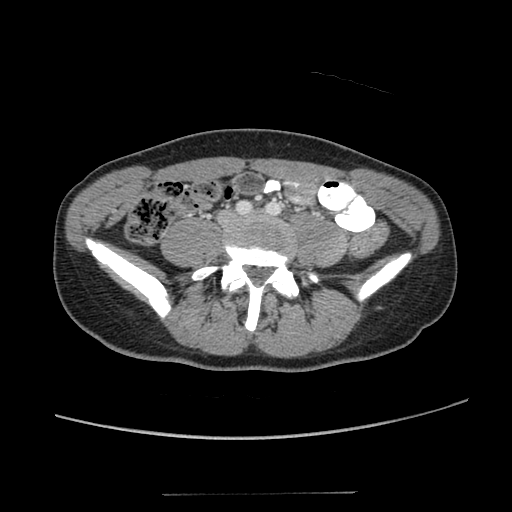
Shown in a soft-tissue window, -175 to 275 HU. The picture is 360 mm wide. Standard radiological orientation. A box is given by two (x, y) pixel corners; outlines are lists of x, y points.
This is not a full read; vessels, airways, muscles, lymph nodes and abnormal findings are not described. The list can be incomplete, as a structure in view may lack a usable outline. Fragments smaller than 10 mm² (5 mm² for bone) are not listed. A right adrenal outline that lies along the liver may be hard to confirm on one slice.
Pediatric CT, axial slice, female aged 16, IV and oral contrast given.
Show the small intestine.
Outline (243, 171) (255, 172) (266, 180) (271, 176) (304, 187) (319, 186) (327, 179) (339, 180) (364, 198) (374, 211) (374, 219) (361, 230) (349, 231) (334, 221) (336, 213) (317, 197) (314, 206) (301, 205) (289, 200) (283, 191) (239, 195) (233, 200) (220, 198) (208, 210) (187, 216) (172, 196) (142, 186) (149, 176) (186, 181) (213, 179) (225, 183).
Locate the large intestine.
At (123, 193)-(177, 245); (348, 218)-(389, 258).
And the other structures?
Skeleton: outline (88, 239) (97, 244) (102, 244) (153, 276) (165, 290) (165, 298) (170, 306) (168, 312) (161, 316) (153, 308) (146, 296) (120, 277) (107, 264) (99, 261) (88, 247) (86, 243); (192, 266)-(215, 279); outline (227, 246) (271, 250) (284, 256) (286, 258) (284, 265) (291, 272) (298, 288) (298, 293) (295, 296) (283, 294) (271, 283) (266, 282) (277, 268) (276, 266) (244, 264) (242, 268) (252, 284) (256, 287) (263, 287) (257, 323) (252, 331) (245, 326) (250, 297) (249, 286) (245, 283) (234, 290) (230, 290) (228, 284) (223, 287) (221, 283) (223, 268) (232, 260) (226, 250); (310, 275)-(317, 281); outline (404, 254) (409, 254) (409, 259) (394, 276) (369, 295) (363, 298) (360, 297) (360, 289) (367, 280) (375, 275) (391, 261)
Outer skin contour: outline (228, 128) (265, 128) (323, 138) (400, 168) (426, 182) (445, 206) (457, 258) (455, 288) (442, 315) (400, 349) (371, 359) (308, 371) (217, 371) (172, 361) (140, 359) (107, 347) (78, 326) (62, 305) (53, 270) (56, 218) (67, 193) (107, 162) (182, 136)